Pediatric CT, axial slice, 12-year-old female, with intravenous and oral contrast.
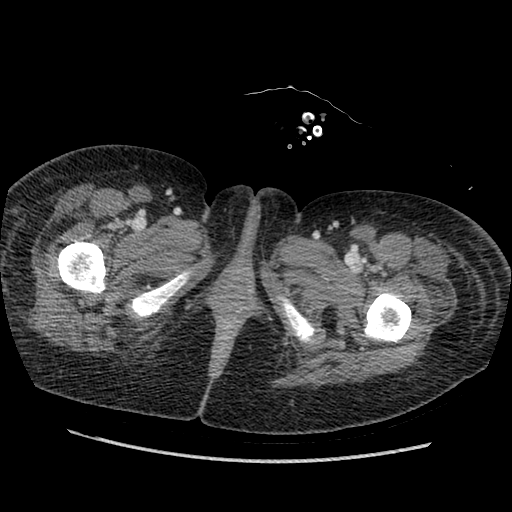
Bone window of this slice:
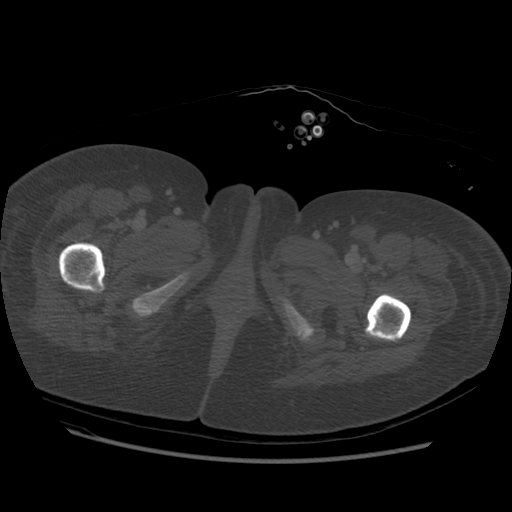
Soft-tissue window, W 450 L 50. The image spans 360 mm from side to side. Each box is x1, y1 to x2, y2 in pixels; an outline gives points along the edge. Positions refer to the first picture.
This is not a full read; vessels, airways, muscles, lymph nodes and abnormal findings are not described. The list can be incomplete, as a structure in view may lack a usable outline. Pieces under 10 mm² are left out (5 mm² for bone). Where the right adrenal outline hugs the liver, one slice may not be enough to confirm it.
On this slice:
[{"structure": "right proximal femur", "location": ["x1=59 y1=242 x2=104 y2=292"], "area": "about 9.4 cm² on this slice"},
{"structure": "left proximal femur", "location": ["x1=365 y1=294 x2=411 y2=339"], "area": "about 7.9 cm² on this slice"},
{"structure": "other bones", "location": ["outline [184, 273, 185, 279, 183, 283, 171, 295, 166, 298, 165, 301, 159, 306, 156, 311, 153, 311, 147, 315, 139, 315, 133, 309, 132, 303, 135, 298, 139, 297, 144, 293, 150, 292, 161, 287]", "outline [286, 303, 292, 306, 313, 329, 313, 332, 311, 335, 308, 336, 308, 339, 302, 339, 299, 335, 297, 335, 297, 331, 293, 327, 284, 306, 284, 304]"]},
{"structure": "outer skin contour", "location": ["outline [103, 144, 139, 146, 181, 158, 197, 169, 211, 193, 236, 185, 254, 189, 275, 188, 299, 204, 307, 204, 336, 192, 385, 190, 430, 198, 461, 212, 491, 237, 511, 267, 509, 298, 487, 362, 477, 373, 434, 401, 395, 419, 297, 437, 241, 433, 195, 420, 103, 409, 48, 393, 35, 383, 24, 363, 1, 295, 1, 217, 12, 186, 25, 174, 67, 152]"]}]